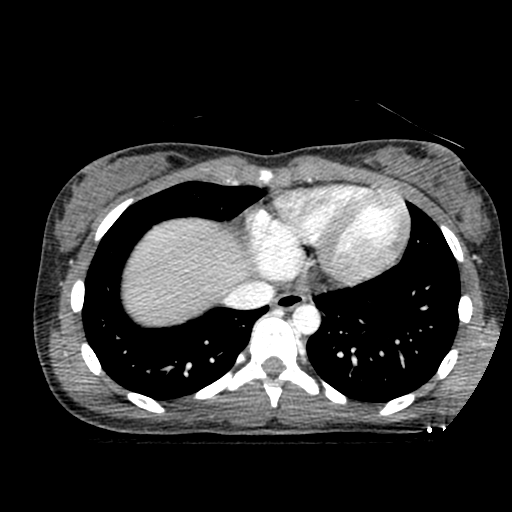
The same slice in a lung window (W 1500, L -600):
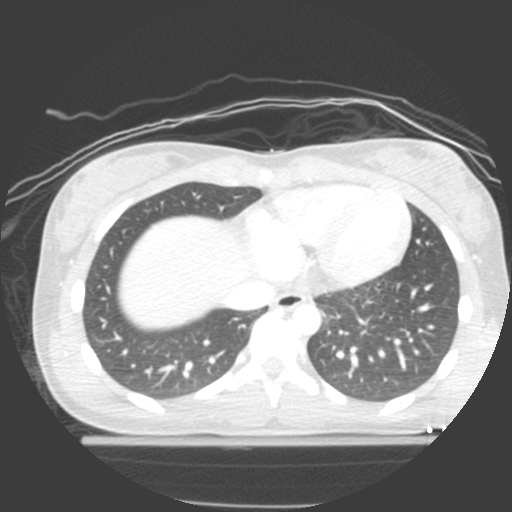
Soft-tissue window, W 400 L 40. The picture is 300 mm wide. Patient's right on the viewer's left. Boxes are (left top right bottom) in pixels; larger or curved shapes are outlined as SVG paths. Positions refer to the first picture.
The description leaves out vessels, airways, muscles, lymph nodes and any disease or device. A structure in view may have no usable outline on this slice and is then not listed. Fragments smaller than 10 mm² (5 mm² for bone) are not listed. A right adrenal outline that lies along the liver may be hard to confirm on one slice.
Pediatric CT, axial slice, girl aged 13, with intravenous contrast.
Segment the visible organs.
| Label | Position |
|---|---|
| Right breast | outline M133 154H160L168 160L169 168L161 175L110 201L91 221L78 246L68 253L63 252L55 238L54 222L59 203L71 182L82 170L99 160L115 155Z |
| Right lung | outline M186 182L252 186L258 188L262 195L228 218L175 215L152 223L133 244L121 266L117 283L121 311L137 328L161 331L189 324L217 308L240 312L265 310L252 322L247 342L223 374L189 393L160 399L129 389L107 372L88 340L82 312L88 271L106 233L131 206Z with a hole M220 351L223 353L211 364L207 359Z with a hole M175 359L178 361L176 368L165 377V373L158 370Z with a hole M187 361L194 365L190 376L185 378L181 370Z |
| Liver | outline M184 217L212 220L230 227L245 250L250 273L218 301L193 317L162 327L141 325L129 316L121 303L126 262L151 228L163 221Z |
| Heart | outline M334 183L385 189L401 197L409 216V234L399 261L358 284L343 285L323 272L316 248L302 243L306 262L293 280L274 282L256 279L244 242L243 222L247 210L261 208L276 220L280 216L273 199L278 194Z |
| Spinal canal | (261 356 285 377) |
| Esophagus | (274 293 305 311) |
| Left lung | outline M410 205L437 227L455 261L459 279L457 326L447 352L421 384L384 401L359 399L331 385L310 360L308 341L327 319L315 299L323 294L352 289L397 266L412 233Z with a hole M425 303L430 307L420 312L417 308Z with a hole M395 337L400 339L399 347L406 358L404 370L393 343Z with a hole M352 345L358 348V366L349 378V348Z with a hole M338 349L345 354L341 359L335 356Z |
| Left breast | outline M422 144L439 146L450 152L485 200L491 224L480 244L468 240L449 215L423 190L370 166L359 156L361 152L372 148Z |
| Bones | (70 280 83 311); outline M83 344H86L92 350L97 358L100 366V371L98 374H95L90 370L82 357L81 347Z; outline M129 199H131V202L120 213L106 231L98 239H96L95 236L97 229L104 218L113 209Z; outline M130 393L140 394L152 399L163 409V411L155 412L140 407L129 399L128 394Z; outline M264 317H273L289 323L298 335L299 349L295 356V362L313 380L318 392L312 394L290 380L279 379V375L286 366L277 356L272 355L261 364L266 375L264 378H253L235 389L225 387L208 398H197L196 394L200 390L228 373L233 377L250 362L253 332L256 324Z; (260 170 271 181); (264 383 281 406); (323 382 345 403); outline M408 394H412L413 399L404 408L386 415L380 413L390 401Z; outline M452 350H456L457 352L456 361L449 372L444 377L441 378L439 376L438 369L444 358Z; outline M442 226L446 227L456 237L462 251L463 259L461 261L454 255L448 244L442 231Z; (458 296 472 322) |
| Skin surface | outline M374 139L423 140L447 147L487 191L499 219L509 283L503 321L482 375L463 406L446 425L407 432L346 428L299 434L138 433L86 423L56 400L36 354L34 292L48 213L61 188L82 167L116 150L151 142H189L255 153H276L305 146Z |